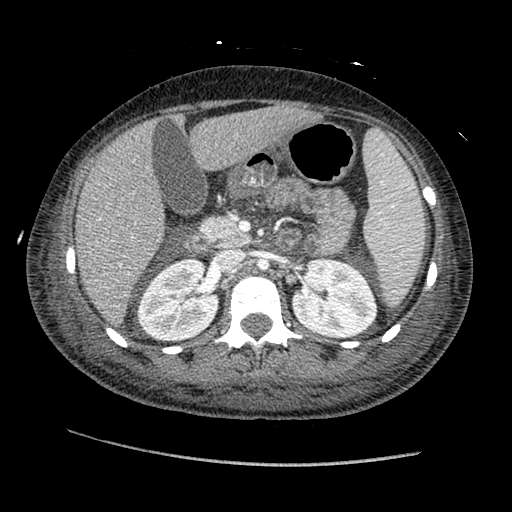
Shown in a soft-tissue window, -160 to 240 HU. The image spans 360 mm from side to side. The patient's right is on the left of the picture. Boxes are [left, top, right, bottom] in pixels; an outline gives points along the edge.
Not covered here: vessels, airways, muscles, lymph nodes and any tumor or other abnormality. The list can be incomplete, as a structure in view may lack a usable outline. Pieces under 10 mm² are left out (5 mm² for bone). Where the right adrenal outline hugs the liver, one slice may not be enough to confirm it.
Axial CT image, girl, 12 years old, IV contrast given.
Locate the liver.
Outline 176,111 185,115 183,130 173,117 162,116 154,121 149,136 151,171 165,206 165,233 158,250 135,282 124,324 118,327 96,308 82,283 75,242 78,200 94,162 107,145 146,119; outline 270,106 304,108 319,112 323,116 250,152 233,164 210,170 202,164 185,133 194,125 205,118.
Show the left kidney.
Outline 314,259 341,262 355,269 365,279 373,294 377,312 363,330 350,336 329,336 309,329 298,319 292,308 292,299 304,285 307,263.
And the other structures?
- Vertebral canal: outline 253,313 264,314 271,320 270,328 259,337 249,335 240,326 241,321 246,316
- Gallbladder: outline 163,119 172,120 179,128 205,180 206,196 203,206 193,214 178,213 168,202 154,175 153,130 155,125
- Spleen: outline 372,126 385,133 407,164 417,186 424,216 424,244 417,271 406,296 393,307 386,303 378,267 364,234 368,180 362,159 362,143 366,131
- Stomach: outline 260,151 266,152 273,157 277,167 277,174 271,182 264,185 255,185 248,180 245,165 252,154; outline 321,121 333,122 347,128 355,143 353,164 341,179 332,184 319,184 307,179 292,165 286,151 287,143 295,132
- Pancreas: outline 215,217 224,217 233,220 236,223 240,232 245,236 245,238 240,242 214,245 202,226 205,221
- Duodenum: outline 195,229 201,230 207,236 208,249 202,255 193,253 187,248 186,238 188,234; outline 290,228 295,228 299,231 299,238 293,249 288,252 285,252 282,251 276,245 276,240 278,235 282,231
- Small bowel: outline 288,177 303,180 312,189 339,186 354,203 353,224 345,247 340,253 327,257 310,255 304,243 308,234 317,226 317,222 312,217 293,209 276,210 268,204 266,201 268,188 275,181
- Right kidney: outline 187,258 199,260 204,264 205,273 197,288 203,294 216,296 218,304 215,314 210,323 194,335 175,341 158,339 150,335 139,321 141,298 148,285 162,270
- Bone: [66, 248, 74, 272]; [106, 328, 127, 346]; [163, 346, 181, 354]; outline 249,277 267,279 275,286 279,297 283,324 291,332 301,337 289,337 285,345 281,342 277,344 267,340 260,343 260,338 271,329 273,322 266,313 256,311 242,317 238,323 239,328 251,337 255,343 247,341 236,347 230,346 226,341 220,339 230,326 232,315 229,312 234,288 243,279; [342, 341, 358, 347]; [382, 325, 399, 341]; [423, 187, 435, 204]; [427, 263, 437, 286]
- Body surface (skin): outline 232,64 307,70 336,78 370,94 408,120 430,143 449,173 465,214 471,242 473,277 469,302 457,332 436,363 411,387 388,401 342,417 298,421 220,419 158,409 113,393 85,375 54,346 36,317 26,280 26,234 65,154 98,121 147,88 187,72